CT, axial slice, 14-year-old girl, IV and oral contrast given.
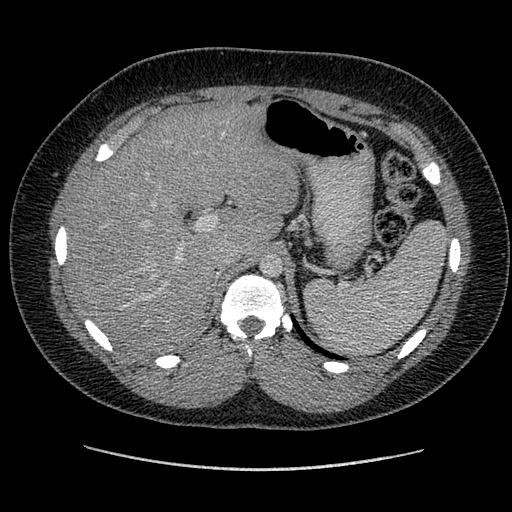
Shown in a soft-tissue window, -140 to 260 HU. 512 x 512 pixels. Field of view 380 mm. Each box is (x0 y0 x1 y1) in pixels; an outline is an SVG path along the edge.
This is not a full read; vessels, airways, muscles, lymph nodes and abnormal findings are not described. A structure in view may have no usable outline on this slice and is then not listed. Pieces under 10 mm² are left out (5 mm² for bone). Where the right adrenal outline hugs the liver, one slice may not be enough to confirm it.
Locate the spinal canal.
At (242 317 261 334).
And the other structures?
Liver: outline M231 102H244L260 108L258 137L265 146L294 164L299 178L297 201L270 239L222 271L207 318L191 340L172 351L157 354L122 347L101 331L80 300L68 260L67 239L71 226L105 165L148 122L177 108Z
Spleen: outline M431 219L439 221L445 230L446 250L433 296L415 325L390 347L367 356L342 353L323 343L312 331L306 317L303 300L306 284L323 279L339 285H352L372 278L393 260L414 227Z
Stomach: outline M277 98L303 102L346 126L370 147L373 154L375 179L371 238L346 271H338L331 266L314 228V195L304 163L270 147L263 140L264 112Z
Large intestine: outline M391 150L406 155L414 164L417 172L413 181L419 185L421 191L419 203L413 210V220L406 236L395 246L383 247L376 243L372 221L389 200L382 173V164Z
Bones: (55 228 66 263); outline M87 320L93 323L108 339L109 344L112 347L110 350H107L100 345L90 334L85 324Z; (96 144 112 160); (156 355 179 368); outline M246 275L261 277L275 286L280 295L283 310L281 314L283 316L287 315L291 322L289 330L284 327L281 320L270 336L257 339L255 336L262 330L265 322L252 314L237 321L238 327L246 336L244 338L234 337L227 330V326L220 317L222 303L230 286L237 279Z; (324 361 348 373); outline M420 330H425V334L421 341L410 352L399 358L398 354L401 351L404 344L415 333Z; (423 162 439 183); (449 239 460 271)
Skin surface: outline M209 46L333 52L395 66L436 90L475 138L495 180L510 226V282L497 321L483 345L455 375L422 400L373 421L323 431L168 425L124 413L87 396L61 376L34 343L14 296L8 251L14 199L32 157L55 126L85 96L120 70L157 54Z